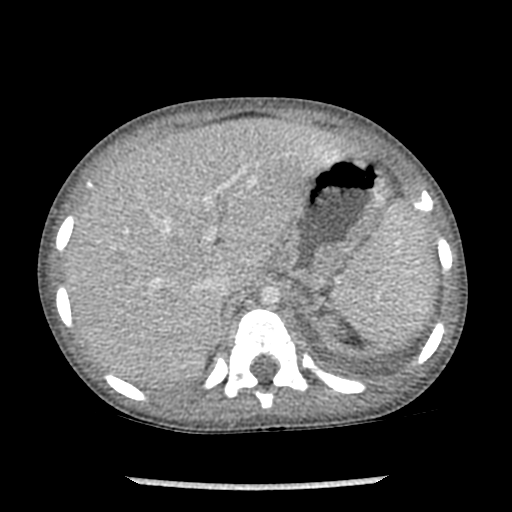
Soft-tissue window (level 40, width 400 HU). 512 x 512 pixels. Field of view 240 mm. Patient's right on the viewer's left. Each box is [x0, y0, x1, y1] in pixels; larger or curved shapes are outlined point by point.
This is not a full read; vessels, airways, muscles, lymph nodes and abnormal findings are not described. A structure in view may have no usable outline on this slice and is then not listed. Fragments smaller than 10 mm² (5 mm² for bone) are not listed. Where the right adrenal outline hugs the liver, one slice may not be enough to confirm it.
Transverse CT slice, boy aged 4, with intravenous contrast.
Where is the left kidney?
At [320, 315, 347, 339].
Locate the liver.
Outline 254,120 290,122 337,134 353,141 358,149 305,176 266,264 221,300 203,363 196,373 167,387 141,385 119,377 90,352 74,317 69,292 69,265 74,233 82,211 104,176 140,150 185,132.
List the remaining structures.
Spinal canal: [250, 353, 279, 380]
Spleen: outline 397,198 404,199 411,206 426,232 435,259 436,291 431,309 420,326 399,341 376,344 357,332 331,294
Stomach: outline 361,157 375,158 388,175 389,195 380,217 323,286 312,288 288,277 278,269 278,255 310,177 341,160
Right adrenal gland: [212, 314, 221, 353]
Left adrenal gland: [312, 294, 331, 310]
Bones: [56, 216, 73, 250]; [56, 287, 71, 325]; [88, 182, 93, 187]; outline 108,375 112,375 131,384 143,394 144,398 141,400 136,400 120,393 108,383 106,379 106,376; outline 255,309 270,311 283,323 294,345 298,371 307,386 303,390 288,385 277,386 274,383 273,378 280,369 280,363 269,352 260,352 249,365 249,371 257,380 255,385 241,387 230,397 225,392 229,380 228,372 215,385 209,388 205,386 218,358 229,366 239,323 248,312; [256, 392, 272, 407]; outline 305,354 311,359 313,364 319,370 344,379 359,382 364,387 363,389 359,392 354,393 343,393 336,391 330,387 312,368 305,367 303,365 302,361; [414, 191, 432, 211]; [418, 323, 443, 363]; [438, 239, 452, 269]
Skin surface: outline 245,96 314,100 345,108 371,120 420,161 451,208 462,243 467,276 467,305 461,334 448,362 433,382 411,402 380,419 320,429 227,434 186,433 154,427 127,417 103,401 72,368 49,327 38,289 40,241 52,203 78,162 113,130 152,110 192,100